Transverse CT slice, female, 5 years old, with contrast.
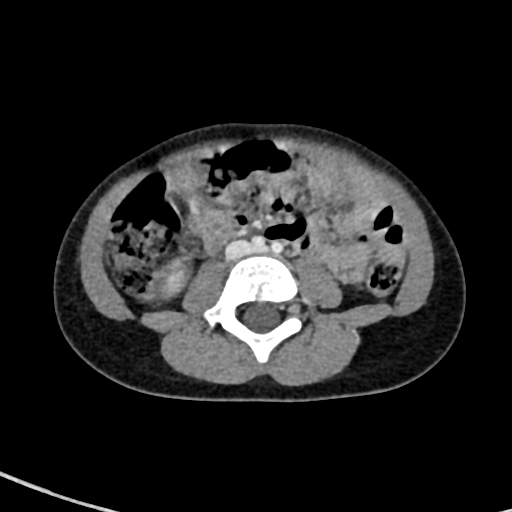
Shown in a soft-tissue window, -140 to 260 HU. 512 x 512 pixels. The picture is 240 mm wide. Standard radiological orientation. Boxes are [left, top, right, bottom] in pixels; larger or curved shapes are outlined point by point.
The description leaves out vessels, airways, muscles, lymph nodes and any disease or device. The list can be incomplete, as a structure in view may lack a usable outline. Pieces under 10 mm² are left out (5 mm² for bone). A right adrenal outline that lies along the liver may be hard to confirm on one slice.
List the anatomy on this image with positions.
- Large intestine: outline 153,169 163,172 168,188 187,202 189,229 201,244 201,251 193,266 178,266 165,273 157,281 155,298 142,303 126,295 113,282 106,267 104,241 108,221 118,202; [366, 261, 402, 298]; about 20.9 cm² on this slice
- Right kidney: [157, 269, 190, 299]; about 1.5 cm² on this slice
- Small intestine: outline 251,136 323,148 361,168 386,193 403,221 407,237 404,261 375,258 361,281 342,283 318,261 262,235 263,229 271,224 291,223 295,219 291,213 273,213 252,220 224,246 220,254 207,258 203,253 203,242 191,226 191,203 171,186 160,164 204,144; about 48.8 cm² on this slice
- Skeleton: outline 256,257 281,262 295,282 296,292 290,299 283,301 244,301 235,307 235,318 257,334 266,334 290,318 296,318 301,323 297,331 271,349 264,362 257,359 246,342 225,329 219,321 211,325 204,315 218,302 233,268 243,260
- Outer skin contour: outline 225,122 292,122 336,130 379,152 416,183 447,228 459,254 465,281 461,325 449,349 433,367 404,385 368,395 302,402 198,401 130,389 95,370 75,352 60,328 53,298 55,263 62,238 74,214 96,185 130,158 180,132